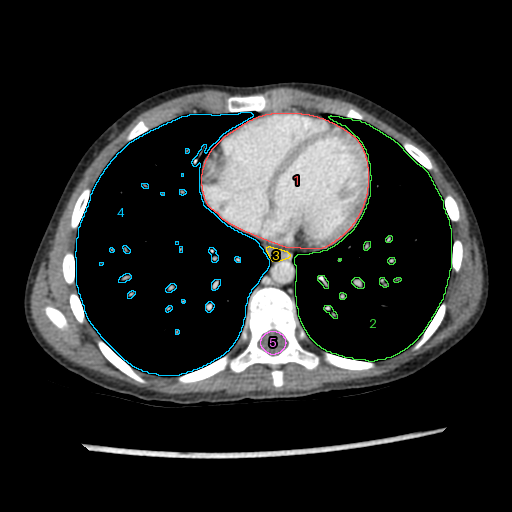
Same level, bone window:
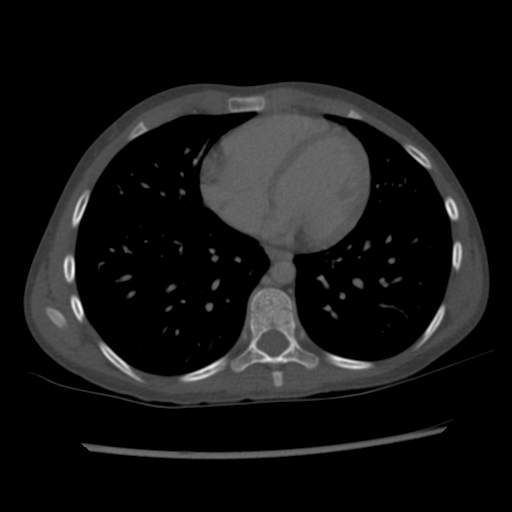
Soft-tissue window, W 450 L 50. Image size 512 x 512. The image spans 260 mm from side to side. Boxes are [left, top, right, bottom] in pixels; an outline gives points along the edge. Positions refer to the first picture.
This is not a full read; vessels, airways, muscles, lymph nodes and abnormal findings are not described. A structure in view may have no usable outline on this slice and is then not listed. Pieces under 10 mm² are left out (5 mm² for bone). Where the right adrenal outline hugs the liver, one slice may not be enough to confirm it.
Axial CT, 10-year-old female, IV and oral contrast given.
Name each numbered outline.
1: heart
2: left lung
3: esophagus
4: right lung
5: spinal canal
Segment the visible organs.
| Structure | Location |
|---|---|
| Spinal canal | [260, 331, 286, 354] |
| Right lung | outline 240,112 251,112 253,116 224,133 206,153 204,144 191,162 194,166 200,163 199,191 203,204 228,226 255,239 269,259 269,266 247,298 241,331 228,351 202,367 179,375 142,371 124,360 100,336 88,320 78,293 76,238 90,194 110,161 139,136 189,114; 86.5 cm² |
| Left lung | outline 330,115 365,122 397,142 428,172 449,219 451,268 443,299 418,338 404,350 385,359 353,359 326,351 309,337 298,316 294,257 326,250 340,241 358,222 370,195 370,164 366,150 356,136 344,125 330,119 with a hole 355,277 364,283 362,288 351,282; 58.7 cm² |
| Heart | outline 271,113 301,113 323,118 349,132 363,148 368,167 363,207 352,226 325,247 285,247 268,241 228,223 204,199 201,174 211,149 247,121; 46.2 cm² |
| Esophagus | [266, 246, 290, 261] |
| Bones | [46, 307, 65, 327]; [62, 255, 74, 282]; [70, 295, 83, 321]; [71, 191, 88, 226]; outline 101,343 106,345 126,363 141,380 138,381 114,365 101,351; [129, 122, 146, 138]; outline 221,359 225,360 225,365 222,369 213,375 193,382 185,382 181,379 183,376 200,370; [226, 97, 263, 111]; outline 264,288 280,290 291,300 295,320 293,334 299,346 317,359 317,364 314,367 309,369 300,363 288,361 285,363 257,362 241,371 232,369 231,362 246,350 252,338 249,325 252,296 with a hole 273,326 289,342 289,345 276,356 268,355 256,345 261,335; [272, 371, 282, 386]; outline 331,354 341,358 356,360 360,362 367,362 371,365 366,369 359,370 339,367 333,364 328,358 328,356; [348, 110, 360, 117]; [405, 144, 431, 167]; outline 441,306 445,308 441,321 431,335 419,346 417,346 422,340 426,330; [445, 197, 459, 219]; [452, 242, 462, 269] |
| Skin surface | outline 283,82 322,84 357,94 409,124 441,156 471,206 485,250 487,297 474,326 435,360 394,383 284,401 180,405 145,400 96,385 58,363 41,347 28,325 25,289 34,256 56,205 90,146 131,108 166,90 199,84 256,86 |